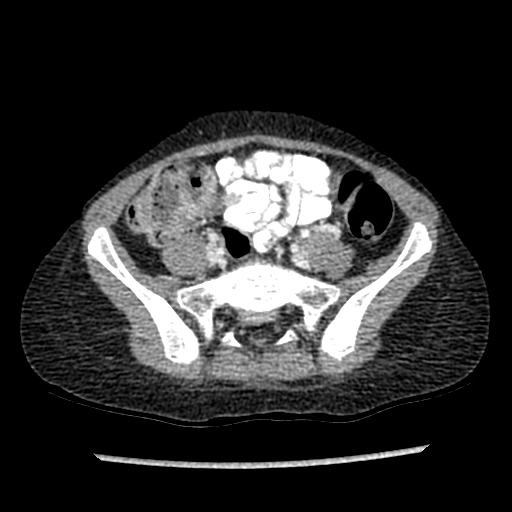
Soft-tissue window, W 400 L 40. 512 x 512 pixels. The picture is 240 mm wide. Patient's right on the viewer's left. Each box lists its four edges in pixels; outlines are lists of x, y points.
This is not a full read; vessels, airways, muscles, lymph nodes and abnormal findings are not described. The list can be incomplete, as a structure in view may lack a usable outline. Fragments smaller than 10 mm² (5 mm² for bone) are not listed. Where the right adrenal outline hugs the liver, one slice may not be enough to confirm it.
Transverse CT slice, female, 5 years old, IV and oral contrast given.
Outlined structures:
- Small intestine: outline (260, 148) (291, 154) (315, 154) (334, 173) (331, 212) (320, 221) (295, 228) (264, 253) (259, 251) (250, 236) (230, 229) (221, 221) (215, 172) (219, 159)
- Large intestine: outline (182, 159) (205, 162) (215, 170) (213, 216) (218, 222) (243, 232) (252, 245) (249, 255) (239, 264) (228, 262) (216, 234) (210, 229) (191, 231) (163, 249) (128, 229) (126, 207) (139, 183) (159, 166); outline (350, 168) (359, 168) (372, 175) (389, 196) (393, 205) (394, 213) (391, 223) (386, 233) (375, 241) (362, 242) (353, 238) (336, 206) (333, 195) (334, 185) (339, 176)
- Bones: outline (100, 227) (107, 231) (114, 251) (131, 276) (146, 289) (163, 298) (193, 333) (198, 344) (198, 352) (194, 359) (186, 363) (173, 361) (166, 356) (158, 328) (143, 302) (88, 252) (92, 236); outline (257, 262) (334, 286) (339, 290) (339, 295) (319, 313) (312, 329) (304, 322) (303, 307) (292, 302) (266, 311) (246, 310) (227, 302) (216, 303) (211, 311) (211, 336) (207, 337) (205, 327) (197, 317) (178, 302) (178, 291); left=223, top=332, right=239, bottom=345; left=279, top=330, right=294, bottom=343; outline (416, 223) (422, 224) (428, 233) (431, 242) (429, 250) (391, 278) (370, 300) (357, 328) (352, 351) (343, 355) (339, 360) (324, 351) (322, 349) (322, 338) (328, 326) (356, 292) (374, 282) (394, 264)
- Skin surface: outline (232, 109) (294, 112) (338, 127) (393, 159) (430, 191) (475, 259) (488, 293) (490, 319) (487, 342) (478, 363) (467, 376) (443, 389) (354, 415) (261, 414) (192, 422) (93, 403) (55, 387) (36, 373) (22, 347) (20, 314) (29, 282) (42, 259) (89, 199) (124, 166) (188, 122) (209, 113)